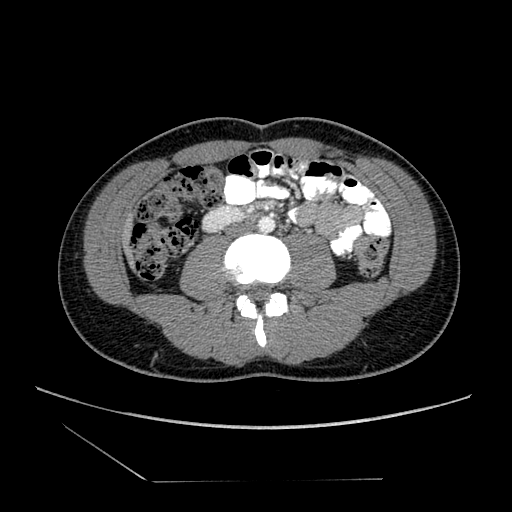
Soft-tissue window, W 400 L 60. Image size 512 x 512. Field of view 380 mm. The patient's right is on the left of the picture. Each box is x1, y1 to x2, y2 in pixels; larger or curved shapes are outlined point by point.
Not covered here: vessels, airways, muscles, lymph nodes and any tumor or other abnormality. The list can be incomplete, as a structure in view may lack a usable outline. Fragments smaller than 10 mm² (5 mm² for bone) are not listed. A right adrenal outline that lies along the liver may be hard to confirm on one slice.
Axial CT image, 15 y, boy, with intravenous and oral contrast.
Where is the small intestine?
Outline [255, 148, 269, 148, 294, 159, 328, 161, 342, 167, 380, 202, 391, 222, 391, 237, 358, 235, 353, 241, 350, 257, 342, 259, 335, 255, 325, 236, 313, 227, 300, 227, 289, 219, 286, 199, 264, 198, 248, 204, 228, 203, 225, 200, 224, 163].
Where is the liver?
Outline [128, 214, 130, 215, 128, 243, 134, 270, 132, 270, 128, 262, 122, 244, 122, 231].
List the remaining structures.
- Large intestine: outline [187, 165, 214, 165, 220, 169, 224, 178, 223, 202, 199, 211, 188, 206, 187, 212, 200, 229, 195, 243, 183, 254, 170, 259, 160, 278, 152, 282, 141, 281, 131, 247, 131, 210, 159, 180]; x1=354 y1=236 x2=389 y2=278
- Duodenum: x1=202 y1=205 x2=244 y2=232
- Bones: outline [251, 236, 265, 236, 270, 239, 277, 239, 287, 249, 289, 268, 280, 280, 274, 283, 258, 280, 242, 283, 238, 280, 239, 272, 226, 266, 224, 257, 230, 245, 241, 238, 249, 238]; outline [241, 296, 245, 296, 254, 305, 255, 311, 263, 323, 263, 330, 265, 334, 265, 343, 263, 345, 261, 345, 258, 342, 254, 332, 258, 320, 255, 317, 244, 316, 238, 309, 236, 303, 238, 298]; x1=266 y1=294 x2=286 y2=315
- Skin surface: outline [218, 117, 261, 124, 298, 117, 330, 120, 382, 142, 420, 172, 449, 215, 459, 252, 459, 286, 451, 317, 436, 341, 422, 355, 387, 373, 348, 381, 296, 381, 263, 376, 194, 383, 132, 371, 102, 357, 81, 339, 66, 315, 58, 286, 60, 246, 74, 209, 97, 179, 137, 146, 182, 124]